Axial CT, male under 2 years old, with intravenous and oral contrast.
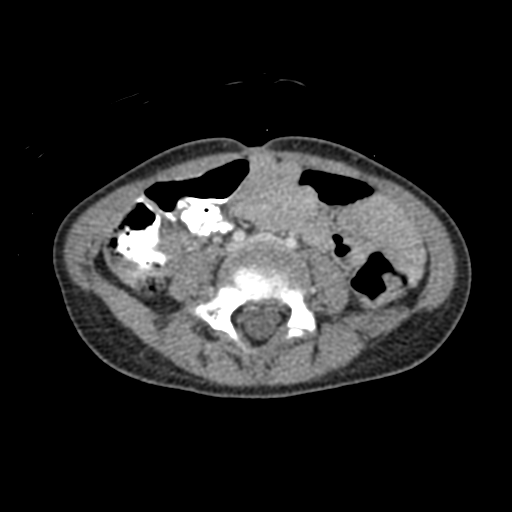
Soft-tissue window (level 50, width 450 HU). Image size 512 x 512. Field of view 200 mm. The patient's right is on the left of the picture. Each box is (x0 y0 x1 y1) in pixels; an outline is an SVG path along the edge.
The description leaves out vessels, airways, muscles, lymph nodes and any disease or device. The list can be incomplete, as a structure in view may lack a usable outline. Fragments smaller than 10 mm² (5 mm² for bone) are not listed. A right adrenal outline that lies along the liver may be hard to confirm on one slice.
Structures:
- Small intestine: outline M247 154L295 160L361 178L379 188L406 212L421 233L426 262L418 284L381 248L370 249L359 264L345 272L331 256L309 246L296 234L257 229L247 221L236 219L229 211L227 216L235 228L227 235H215L201 247L189 251L173 267L169 257L159 248L164 217L142 188L153 180L186 176Z; 30.8 cm²
- Large intestine: outline M138 196H143L163 219L157 249L169 260L171 274L166 292L158 298L145 297L125 284L109 270L103 254L105 236Z; outline M372 250H380L396 268L408 275L412 283V289L409 293L394 301L369 309L358 304L347 281L351 273L365 260Z; 11.0 cm²
- Bones: outline M242 268L248 270L251 268L266 278L277 275L286 283L288 289H298L302 293L305 307L313 317L314 328L311 331L303 329L301 335L288 337L290 328L287 324L292 309L287 303L273 295L256 300L248 299L232 311L230 322L237 336L236 340L225 331L213 328L195 312V309L214 299L221 288L234 287V275Z
- Skin surface: outline M292 136L339 144L393 170L430 195L454 221L469 256L470 286L463 312L444 342L419 364L393 375L276 398L216 397L163 387L130 377L100 359L74 327L55 273L54 243L70 211L105 184L174 146L209 138L256 144Z